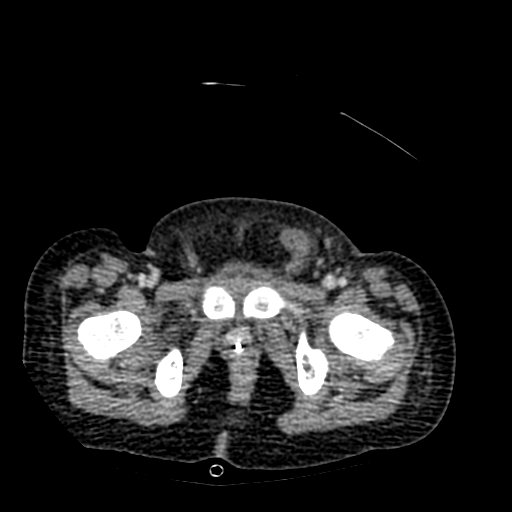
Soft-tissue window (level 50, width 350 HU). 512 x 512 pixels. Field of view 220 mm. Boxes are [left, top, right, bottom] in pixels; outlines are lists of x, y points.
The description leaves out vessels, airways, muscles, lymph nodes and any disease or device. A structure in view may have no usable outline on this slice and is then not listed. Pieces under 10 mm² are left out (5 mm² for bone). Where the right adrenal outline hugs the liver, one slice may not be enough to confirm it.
Axial CT image, 2-year-old boy, IV and oral contrast given.
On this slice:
Gonad (testis): [280, 228, 308, 256]; about 1.2 cm² on this slice
Right proximal femur: [77, 311, 140, 358]; about 4.1 cm² on this slice
Left proximal femur: [329, 313, 393, 360]; about 4.0 cm² on this slice
Other bones: [155, 349, 182, 397]; [203, 287, 234, 318]; [243, 287, 284, 318]; [296, 333, 327, 394]
Outer skin contour: outline 236,196 280,200 313,210 360,246 403,255 428,274 447,306 455,339 451,396 441,419 428,434 409,445 326,465 286,471 253,471 215,462 173,462 99,449 84,443 61,421 36,386 23,354 25,293 30,275 43,253 60,238 88,228 109,230 128,242 138,243 163,216 180,206 199,200